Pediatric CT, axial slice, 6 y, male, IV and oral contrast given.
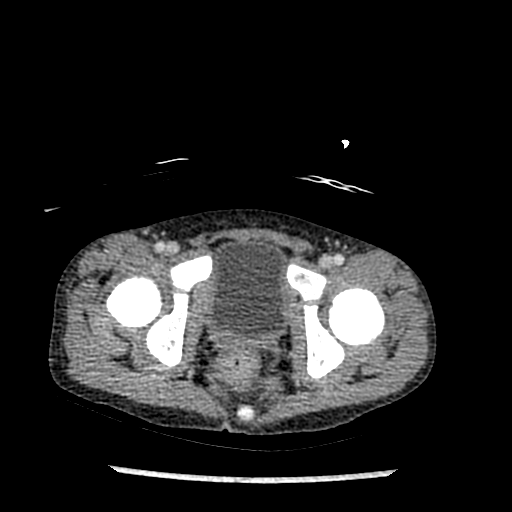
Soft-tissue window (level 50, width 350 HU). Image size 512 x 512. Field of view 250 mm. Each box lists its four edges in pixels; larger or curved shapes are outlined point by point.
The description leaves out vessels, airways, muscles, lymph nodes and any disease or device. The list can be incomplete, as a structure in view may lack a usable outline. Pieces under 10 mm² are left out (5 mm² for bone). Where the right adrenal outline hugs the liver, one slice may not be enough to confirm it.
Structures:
Right proximal femur: outline (132, 276) (147, 278) (157, 286) (161, 306) (158, 314) (151, 321) (139, 326) (124, 327) (114, 318) (106, 301) (116, 288); about 5.1 cm² on this slice
Urinary bladder: outline (245, 241) (269, 244) (284, 255) (285, 324) (276, 331) (232, 335) (205, 318) (214, 291) (215, 253) (226, 244); about 15.3 cm² on this slice
Rectum: outline (235, 348) (242, 348) (258, 352) (264, 360) (264, 365) (261, 370) (254, 376) (243, 380) (231, 379) (219, 375) (213, 367) (214, 359) (220, 353); about 3.1 cm² on this slice
Left proximal femur: outline (348, 290) (370, 292) (382, 308) (383, 327) (377, 337) (370, 343) (346, 343) (338, 338) (330, 327) (329, 313) (331, 305) (339, 294); about 5.9 cm² on this slice
Other bones: outline (175, 293) (183, 293) (187, 295) (187, 314) (182, 336) (182, 354) (180, 360) (178, 363) (168, 367) (150, 352) (146, 338) (151, 327) (163, 316) (172, 312) (174, 308); outline (202, 256) (208, 256) (211, 260) (211, 270) (209, 275) (204, 280) (196, 282) (187, 291) (174, 285) (173, 280) (171, 278) (172, 268) (183, 262); left=240, top=408, right=252, bottom=418; outline (292, 264) (313, 271) (325, 278) (326, 282) (319, 297) (316, 299) (305, 300) (301, 293) (291, 286) (287, 278) (287, 272) (288, 268); outline (305, 305) (317, 306) (316, 315) (319, 323) (341, 346) (344, 352) (344, 357) (341, 362) (325, 375) (318, 378) (312, 377) (307, 372) (307, 340) (303, 307)
Outer skin contour: outline (222, 208) (257, 208) (290, 214) (354, 236) (399, 257) (423, 283) (435, 317) (435, 358) (423, 382) (404, 397) (338, 427) (287, 435) (238, 435) (161, 427) (65, 391) (50, 370) (48, 346) (56, 288) (72, 258) (87, 244) (107, 234)